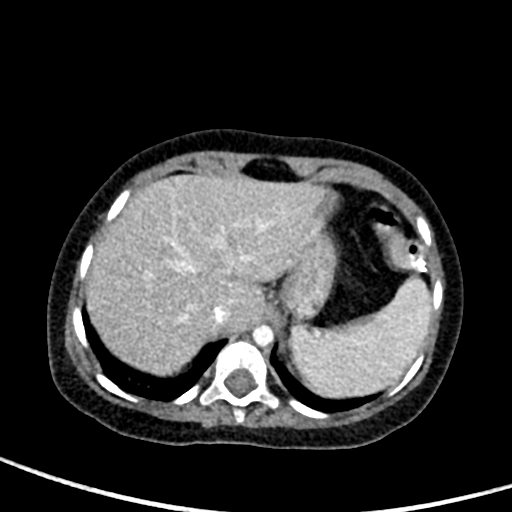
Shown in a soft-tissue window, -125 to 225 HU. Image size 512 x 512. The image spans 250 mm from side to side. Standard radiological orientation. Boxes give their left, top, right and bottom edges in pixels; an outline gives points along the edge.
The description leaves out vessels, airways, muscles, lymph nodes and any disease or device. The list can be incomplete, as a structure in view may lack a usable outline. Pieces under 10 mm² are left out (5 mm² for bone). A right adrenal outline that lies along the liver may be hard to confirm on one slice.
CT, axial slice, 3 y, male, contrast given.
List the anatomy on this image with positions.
Liver: outline (173, 176) (221, 176) (268, 184) (324, 186) (337, 193) (339, 204) (323, 229) (307, 241) (293, 265) (282, 275) (259, 284) (264, 293) (266, 311) (257, 325) (238, 335) (207, 341) (174, 373) (158, 375) (129, 364) (107, 347) (88, 312) (86, 282) (104, 230) (141, 190)
Right lung: outline (216, 343) (220, 343) (221, 345) (210, 363) (188, 388) (172, 397) (160, 398) (135, 393) (117, 383) (110, 374) (110, 372) (116, 374) (131, 386) (152, 392) (156, 392) (161, 389) (163, 387) (162, 383) (164, 381) (170, 381) (171, 383) (165, 387) (168, 390) (172, 391) (177, 388) (175, 381) (176, 379) (189, 373) (201, 361) (209, 348)
Spinal canal: outline (236, 368) (246, 369) (251, 374) (255, 383) (254, 387) (247, 394) (241, 397) (234, 396) (229, 391) (225, 383) (228, 375) (232, 370)
Left lung: outline (278, 365) (284, 368) (290, 377) (310, 394) (328, 402) (349, 401) (352, 404) (346, 408) (340, 407) (336, 409) (326, 409) (315, 407) (303, 402) (296, 397) (287, 387) (278, 372)
Stomach: outline (328, 228) (334, 234) (338, 245) (337, 270) (331, 292) (324, 307) (315, 317) (303, 321) (296, 320) (289, 316) (282, 306) (279, 297) (280, 287) (306, 245)
Left adrenal gland: left=282, top=341, right=286, bottom=353
Spleen: outline (412, 274) (418, 274) (425, 282) (431, 316) (425, 340) (402, 374) (383, 389) (365, 395) (333, 397) (315, 389) (304, 378) (294, 359) (292, 326) (300, 326) (311, 333) (324, 333) (365, 325) (393, 300)
Small intestine: outline (371, 202) (393, 210) (411, 224) (416, 237) (426, 250) (428, 262) (426, 274) (395, 271) (387, 265) (382, 244) (366, 217) (366, 208)
Bones: left=73, top=309, right=85, bottom=344; left=80, top=246, right=92, bottom=276; outline (99, 374) (109, 380) (122, 392) (133, 398) (135, 401) (108, 390) (100, 383) (97, 377); left=108, top=191, right=128, bottom=219; left=176, top=386, right=197, bottom=404; outline (238, 342) (245, 342) (253, 346) (263, 359) (265, 364) (265, 390) (277, 400) (275, 407) (258, 399) (250, 401) (243, 406) (235, 405) (220, 397) (211, 403) (201, 402) (200, 398) (212, 385) (216, 377) (216, 365) (219, 355) (228, 346) with a hole (241, 366) (247, 368) (252, 373) (258, 386) (242, 398) (236, 398) (227, 390) (223, 384) (223, 380) (232, 370); left=235, top=411, right=243, bottom=421; left=290, top=401, right=325, bottom=417; outline (420, 357) (422, 359) (415, 373) (404, 385) (392, 393) (403, 381) (411, 367); left=418, top=218, right=430, bottom=244; left=433, top=282, right=441, bottom=308
Skin surface: outline (217, 128) (328, 138) (367, 148) (408, 170) (428, 191) (441, 212) (455, 244) (462, 273) (463, 313) (459, 336) (445, 375) (430, 401) (411, 421) (382, 439) (341, 450) (151, 443) (120, 435) (102, 426) (69, 403) (57, 388) (48, 360) (46, 312) (54, 266) (72, 224) (99, 187) (135, 154) (175, 136)